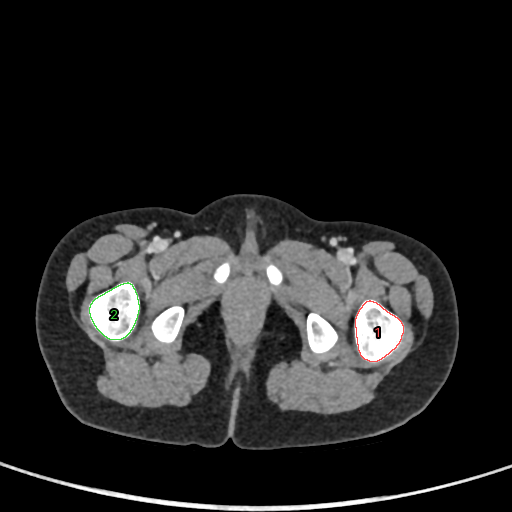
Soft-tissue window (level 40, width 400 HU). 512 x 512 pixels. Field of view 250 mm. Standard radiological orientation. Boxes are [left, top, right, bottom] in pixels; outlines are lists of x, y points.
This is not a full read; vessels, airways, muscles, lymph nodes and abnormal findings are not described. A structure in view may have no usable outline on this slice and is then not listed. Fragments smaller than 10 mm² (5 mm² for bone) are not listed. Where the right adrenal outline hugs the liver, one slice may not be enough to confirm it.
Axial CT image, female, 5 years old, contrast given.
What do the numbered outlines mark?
1: left proximal femur
2: right proximal femur
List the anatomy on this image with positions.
Right proximal femur at [89, 282, 139, 339]. Left proximal femur at [355, 300, 403, 361]. Other bones: [152, 306, 183, 341]; [215, 264, 229, 281]; [267, 266, 281, 283]; [307, 314, 337, 352]. The outer skin contour is at outline 235,194 277,198 310,218 383,226 419,241 439,258 455,293 458,341 451,370 424,409 395,429 373,437 269,452 240,448 230,438 219,446 208,448 195,443 170,443 123,435 87,425 69,412 44,362 35,324 40,281 59,241 78,224 101,214 146,207 195,210.